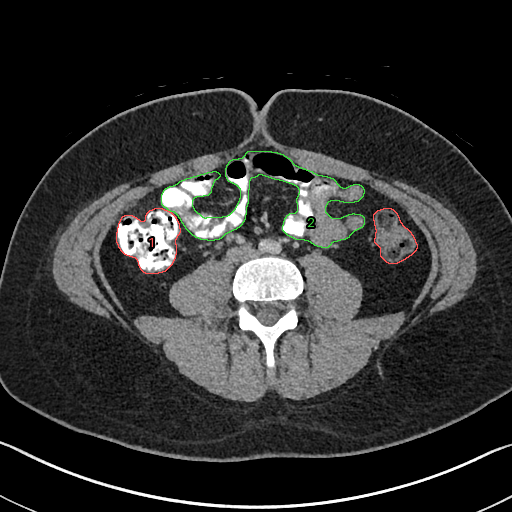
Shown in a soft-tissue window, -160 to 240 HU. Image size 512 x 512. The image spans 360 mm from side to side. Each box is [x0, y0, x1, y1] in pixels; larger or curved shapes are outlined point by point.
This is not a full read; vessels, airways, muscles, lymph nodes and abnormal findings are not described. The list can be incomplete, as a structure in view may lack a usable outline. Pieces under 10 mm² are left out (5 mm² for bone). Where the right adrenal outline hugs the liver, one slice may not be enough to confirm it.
Pediatric CT, axial slice, male aged 13, contrast given.
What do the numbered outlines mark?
1: large bowel
2: small bowel
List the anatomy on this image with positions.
| Structure | Location |
|---|---|
| Small bowel | outline 247,151 283,154 299,167 333,178 343,188 361,185 364,193 358,201 331,200 325,211 332,218 360,214 364,217 363,226 328,247 287,235 282,230 283,221 286,215 297,210 299,190 291,183 261,174 249,181 244,221 219,239 195,237 173,211 161,204 165,188 186,178 216,171 220,176 214,181 211,192 195,197 192,205 205,218 228,215 239,200 240,189 227,180 225,168 230,160 241,158; area 44.2 cm² |
| Large bowel | outline 154,208 162,208 171,212 179,223 180,232 175,240 176,254 172,264 165,271 145,273 140,269 134,257 126,255 120,250 116,242 116,232 122,216 132,215 143,221 146,213; [373, 208, 417, 263]; area 24.0 cm² |
| Bone | outline 262,258 278,258 293,264 303,282 301,292 292,299 246,299 240,301 233,293 233,282 236,272 244,264; outline 242,307 263,326 267,327 273,326 291,310 295,312 297,318 297,323 295,327 284,330 274,342 273,365 269,366 267,364 266,348 261,339 252,330 242,329 239,326 238,312 |
| Body surface (skin) | outline 205,88 232,88 258,102 292,88 357,92 401,108 455,144 510,210 511,392 440,431 378,451 341,457 268,457 215,462 149,455 77,433 27,409 3,389 0,384 1,263 16,223 42,177 75,141 115,114 162,96 |